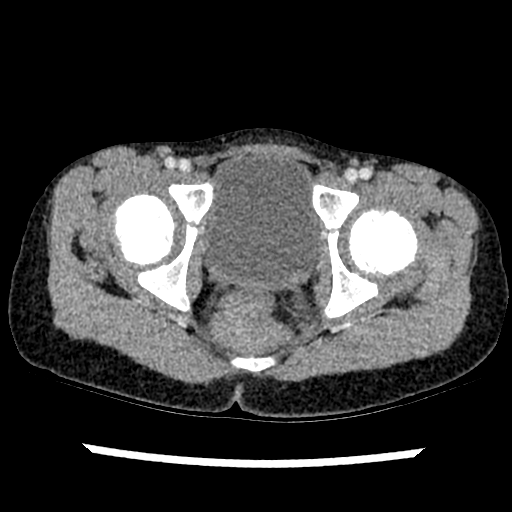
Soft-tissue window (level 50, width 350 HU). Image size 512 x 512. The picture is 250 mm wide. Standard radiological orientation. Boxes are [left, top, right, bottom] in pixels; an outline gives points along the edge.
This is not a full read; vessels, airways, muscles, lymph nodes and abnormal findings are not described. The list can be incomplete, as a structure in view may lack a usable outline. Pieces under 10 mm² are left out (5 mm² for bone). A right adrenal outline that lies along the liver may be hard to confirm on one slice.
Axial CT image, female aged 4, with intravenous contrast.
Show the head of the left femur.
Outline 377,208 392,210 407,220 417,243 413,260 403,269 386,275 369,273 358,267 352,258 349,246 350,234 356,221 364,213; area 8.7 cm².
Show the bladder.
Outline 252,153 277,154 296,160 308,169 311,177 317,253 309,270 297,281 283,287 250,286 228,281 217,276 206,259 207,231 222,167 230,158; area 30.5 cm².
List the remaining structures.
- Head of the right femur: outline 139,195 148,195 159,199 169,211 172,219 171,246 163,257 150,263 137,263 127,259 122,254 115,236 114,214 116,210 126,200; area 8.0 cm²
- Rectum: outline 230,288 251,288 272,293 276,298 272,315 293,329 291,340 283,347 260,356 236,355 217,346 210,334 210,314 218,296; area 10.6 cm²
- Remaining bones: outline 187,225 194,227 197,230 197,234 186,270 185,294 188,300 188,309 184,311 170,305 143,287 138,281 138,275 162,265 167,265 180,254 185,244; [168, 183, 212, 223]; [232, 358, 273, 371]; [312, 185, 358, 229]; outline 336,230 338,232 338,255 342,263 349,272 357,274 361,278 374,283 377,287 377,294 340,316 329,317 325,310 332,291 332,272 327,236
- Body surface (skin): outline 250,128 289,130 342,148 423,164 457,180 480,199 497,231 510,278 510,299 491,350 474,369 443,386 386,405 340,415 283,419 236,410 205,413 152,405 64,379 40,369 23,356 10,324 10,282 29,216 51,180 75,160 109,146 197,140